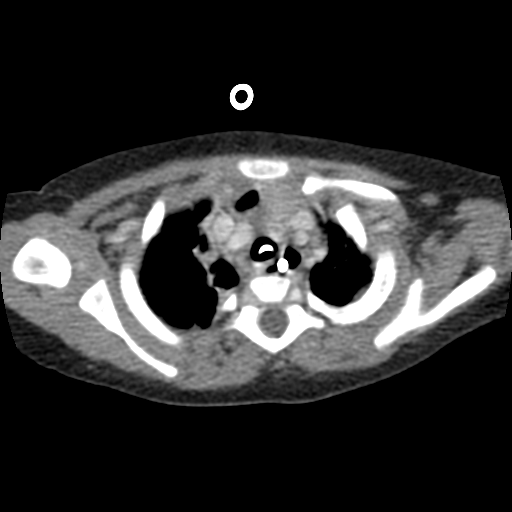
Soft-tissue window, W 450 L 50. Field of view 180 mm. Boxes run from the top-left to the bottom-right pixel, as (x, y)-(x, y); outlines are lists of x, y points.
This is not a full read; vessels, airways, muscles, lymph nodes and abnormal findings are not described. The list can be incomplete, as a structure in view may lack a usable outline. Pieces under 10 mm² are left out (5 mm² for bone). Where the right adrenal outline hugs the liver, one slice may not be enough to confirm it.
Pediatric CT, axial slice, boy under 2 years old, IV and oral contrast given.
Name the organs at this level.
Spinal canal, right lung, left lung, thymus and esophagus.
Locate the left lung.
Outline (332, 227) (338, 228) (343, 233) (345, 239) (343, 244) (345, 246) (350, 243) (358, 254) (365, 258) (369, 270) (369, 275) (366, 279) (356, 288) (350, 299) (343, 304) (330, 303) (321, 298) (314, 292) (311, 283) (313, 269) (321, 264) (330, 252) (330, 230); 3.3 cm².
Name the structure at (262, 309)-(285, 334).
Spinal canal.
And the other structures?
- Right lung: outline (203, 202) (208, 205) (208, 210) (196, 224) (198, 239) (191, 254) (205, 272) (206, 284) (214, 292) (215, 298) (203, 323) (194, 322) (180, 327) (171, 324) (151, 306) (141, 283) (141, 271) (147, 250) (163, 230) (166, 221) (172, 216) (195, 210); (212, 261)-(237, 286); (238, 192)-(256, 208); 8.1 cm²
- Thymus: (262, 191)-(293, 203)
- Esophagus: (262, 242)-(304, 275); 1.1 cm²
- Bones: (13, 238)-(71, 287); outline (101, 279) (105, 282) (117, 316) (126, 333) (139, 347) (153, 358) (174, 367) (177, 371) (175, 375) (167, 376) (143, 360) (130, 348) (121, 336) (107, 329) (94, 316) (80, 307) (79, 302) (82, 296) (89, 288); outline (125, 265) (129, 265) (145, 304) (158, 320) (179, 338) (177, 343) (171, 344) (165, 342) (152, 334) (130, 310) (120, 286) (120, 275); (142, 200)-(164, 242); (225, 296)-(235, 307); outline (293, 304) (297, 304) (306, 313) (321, 320) (323, 325) (321, 327) (311, 326) (306, 328) (287, 345) (275, 352) (262, 347) (236, 328) (231, 327) (242, 308) (246, 305) (252, 305) (260, 311) (256, 323) (263, 334) (270, 338) (279, 338) (289, 324) (286, 308); (238, 159)-(288, 180); (250, 275)-(289, 302); outline (316, 177) (327, 180) (355, 180) (375, 184) (388, 190) (394, 195) (395, 199) (373, 199) (338, 186) (324, 186) (313, 192) (306, 191) (304, 189) (304, 185) (307, 179); outline (387, 251) (393, 256) (396, 271) (393, 286) (381, 305) (364, 319) (351, 323) (337, 323) (310, 306) (307, 298) (308, 292) (330, 308) (335, 309) (341, 309) (359, 300) (373, 281) (379, 254); (336, 204)-(366, 248); outline (487, 266) (494, 270) (495, 277) (482, 290) (456, 305) (431, 323) (410, 329) (381, 347) (375, 344) (374, 340) (378, 334) (397, 316) (405, 305) (408, 290) (414, 281) (420, 279) (423, 286) (419, 307) (419, 311) (423, 314) (434, 308) (458, 286)
- Skin surface: outline (228, 130) (294, 133) (400, 150) (496, 176) (510, 214) (511, 229) (511, 269) (502, 315) (400, 373) (307, 403) (170, 405) (68, 377) (25, 356) (14, 338) (1, 289) (0, 238) (8, 197) (14, 192) (36, 190) (64, 172) (114, 152)